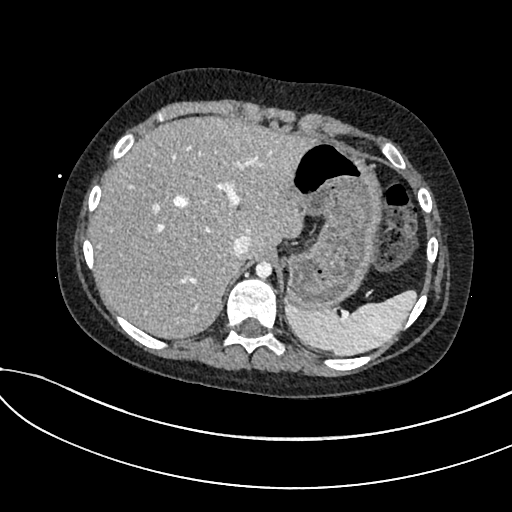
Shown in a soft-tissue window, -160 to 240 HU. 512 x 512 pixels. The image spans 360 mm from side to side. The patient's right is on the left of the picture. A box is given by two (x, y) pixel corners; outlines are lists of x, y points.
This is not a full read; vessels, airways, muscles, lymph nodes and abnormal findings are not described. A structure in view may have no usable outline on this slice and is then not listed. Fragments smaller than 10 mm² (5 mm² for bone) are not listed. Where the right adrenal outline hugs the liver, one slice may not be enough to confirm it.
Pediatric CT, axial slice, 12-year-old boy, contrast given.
Outlined structures:
Vertebral canal at (241, 318)-(260, 336). Liver at outline (196, 117) (231, 119) (272, 132) (318, 141) (299, 156) (289, 175) (291, 192) (302, 217) (301, 232) (294, 237) (284, 237) (264, 256) (247, 259) (240, 266) (225, 286) (218, 313) (206, 328) (188, 337) (165, 338) (133, 324) (103, 300) (94, 274) (89, 223) (99, 205) (106, 175) (134, 144) (168, 122); area 167.9 cm². The spleen is at outline (410, 289) (415, 290) (416, 300) (396, 332) (385, 343) (352, 355) (340, 356) (304, 342) (292, 328) (285, 311) (284, 299) (302, 310) (331, 311) (340, 318) (345, 318) (364, 304) (381, 302); area 23.8 cm². Stomach: outline (323, 142) (333, 144) (372, 170) (381, 191) (381, 207) (373, 231) (367, 271) (357, 289) (330, 309) (307, 310) (286, 298) (289, 261) (293, 254) (303, 253) (317, 242) (326, 217) (322, 213) (308, 215) (302, 210) (292, 188) (291, 173) (306, 150); area 55.5 cm². The large bowel is at outline (391, 181) (401, 182) (407, 188) (417, 207) (418, 240) (414, 253) (403, 264) (384, 273) (377, 271) (370, 260) (374, 234) (384, 202) (383, 191); area 16.0 cm². The bone is at (83, 241)-(93, 267); (88, 186)-(100, 210); (114, 135)-(133, 157); outline (119, 317) (152, 338) (162, 342) (164, 345) (160, 348) (153, 348) (144, 345) (132, 337) (121, 326) (118, 321); outline (231, 331) (245, 338) (258, 338) (265, 336) (269, 333) (282, 346) (283, 351) (278, 354) (267, 345) (262, 344) (258, 345) (250, 352) (248, 352) (241, 343) (235, 342) (225, 344) (225, 341); (228, 280)-(275, 327); (325, 357)-(369, 370); outline (386, 144) (391, 145) (398, 152) (404, 162) (404, 167) (398, 168) (386, 156) (382, 150); outline (424, 295) (426, 300) (422, 310) (417, 317) (408, 326) (406, 326) (411, 311) (417, 301); (418, 188)-(432, 211); (427, 238)-(438, 261). Body surface (skin) at outline (190, 68) (229, 68) (286, 82) (319, 82) (369, 90) (402, 105) (429, 129) (457, 178) (473, 236) (473, 265) (465, 309) (451, 344) (430, 369) (405, 383) (367, 393) (321, 399) (277, 399) (184, 383) (144, 371) (112, 355) (76, 322) (62, 295) (56, 265) (56, 226) (66, 180) (94, 136) (129, 98) (162, 76).